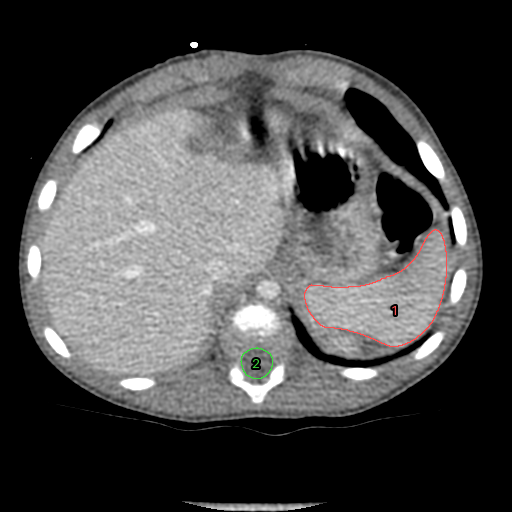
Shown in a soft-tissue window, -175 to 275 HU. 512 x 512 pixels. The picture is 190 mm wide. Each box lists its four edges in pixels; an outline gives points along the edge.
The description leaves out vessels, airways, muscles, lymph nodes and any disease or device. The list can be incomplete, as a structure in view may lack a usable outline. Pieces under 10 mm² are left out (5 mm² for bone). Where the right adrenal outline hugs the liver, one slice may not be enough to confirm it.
Transverse CT slice, boy under 2 years old, with intravenous and oral contrast.
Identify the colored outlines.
1: spleen
2: spinal canal
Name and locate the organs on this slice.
- Liver: outline (177, 108) (192, 111) (201, 120) (200, 128) (186, 143) (192, 154) (213, 155) (233, 162) (270, 164) (280, 197) (281, 241) (262, 269) (236, 285) (219, 284) (213, 290) (207, 339) (194, 361) (179, 369) (156, 374) (109, 373) (82, 360) (64, 340) (51, 318) (43, 286) (43, 252) (48, 224) (68, 181) (99, 145) (127, 126)
- Stomach: outline (248, 103) (289, 112) (321, 134) (349, 144) (361, 154) (368, 172) (370, 215) (378, 250) (372, 273) (356, 281) (334, 283) (315, 279) (299, 268) (291, 243) (291, 210) (282, 162) (274, 154) (252, 149) (240, 131) (240, 110)
- Spinal canal: outline (256, 347) (267, 351) (270, 353) (272, 357) (271, 369) (265, 376) (261, 378) (252, 378) (246, 375) (242, 369) (240, 361) (241, 356) (244, 352)
- Left lung: outline (295, 319) (299, 321) (313, 342) (324, 354) (337, 357) (344, 361) (337, 363) (332, 362) (320, 358) (310, 352) (300, 341) (297, 335) (294, 325); outline (351, 88) (360, 90) (378, 100) (410, 136) (423, 165) (439, 184) (444, 198) (443, 203) (420, 180) (393, 161) (359, 126) (345, 101) (346, 92)
- Spleen: outline (434, 229) (441, 233) (446, 251) (444, 290) (432, 322) (415, 339) (389, 346) (346, 329) (324, 327) (310, 314) (304, 299) (309, 285) (359, 286) (392, 275) (415, 257)
- Left kidney: left=326, top=334, right=361, bottom=353
- Large intestine: outline (381, 166) (391, 168) (419, 188) (428, 197) (435, 211) (435, 220) (431, 228) (419, 239) (409, 258) (398, 265) (389, 263) (385, 256) (373, 204) (372, 173)
- Bones: left=27, top=245, right=40, bottom=278; left=38, top=181, right=56, bottom=209; left=45, top=328, right=68, bottom=356; left=72, top=125, right=99, bottom=152; left=121, top=378, right=153, bottom=390; outline (278, 366) (281, 366) (283, 369) (282, 380) (271, 387) (265, 393) (262, 400) (257, 403) (252, 400) (252, 398) (244, 389) (236, 385) (231, 379) (230, 372) (233, 368) (237, 368) (242, 373) (242, 378) (244, 381) (251, 385) (263, 385) (269, 380) (272, 371); left=344, top=368, right=375, bottom=380; left=415, top=333, right=442, bottom=358; left=418, top=142, right=444, bottom=178; left=451, top=207, right=466, bottom=244; left=451, top=269, right=466, bottom=303
- Skin surface: outline (206, 49) (244, 52) (315, 50) (351, 60) (387, 80) (415, 105) (449, 159) (471, 206) (479, 234) (482, 254) (479, 298) (465, 333) (451, 353) (424, 378) (384, 404) (363, 413) (337, 418) (205, 423) (173, 421) (130, 411) (91, 394) (59, 371) (36, 343) (22, 305) (18, 260) (26, 207) (46, 158) (72, 120) (103, 92) (158, 62)